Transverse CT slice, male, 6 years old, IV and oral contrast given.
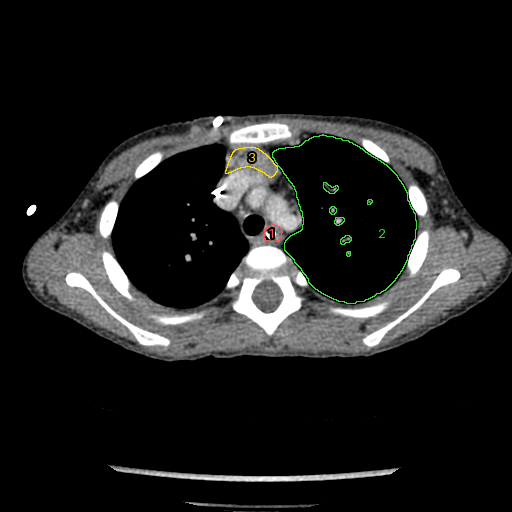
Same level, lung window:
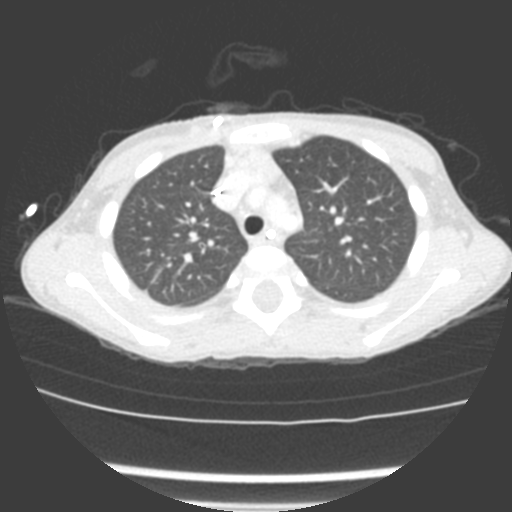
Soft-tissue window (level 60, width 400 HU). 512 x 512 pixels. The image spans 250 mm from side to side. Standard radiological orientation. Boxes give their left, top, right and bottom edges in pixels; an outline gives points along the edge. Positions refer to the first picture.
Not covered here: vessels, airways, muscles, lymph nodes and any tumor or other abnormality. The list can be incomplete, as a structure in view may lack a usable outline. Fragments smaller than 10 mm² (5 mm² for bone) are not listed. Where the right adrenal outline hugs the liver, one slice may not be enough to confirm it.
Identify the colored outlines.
1: esophagus
2: left lung
3: thymus
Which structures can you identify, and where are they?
- Vertebral canal: left=252, top=280, right=283, bottom=312
- Right lung: outline (215, 144) (222, 146) (225, 154) (223, 170) (209, 192) (211, 201) (235, 219) (240, 235) (247, 241) (247, 250) (223, 287) (212, 297) (188, 307) (165, 305) (140, 289) (128, 276) (114, 249) (112, 231) (120, 206) (137, 181) (177, 154)
- Left lung: outline (322, 134) (348, 140) (386, 164) (403, 184) (415, 213) (415, 239) (402, 270) (385, 290) (364, 301) (346, 303) (321, 293) (308, 282) (284, 250) (285, 240) (302, 228) (303, 218) (294, 187) (275, 162) (272, 152) (278, 148) (298, 146)
- Thymus: left=225, top=147, right=277, bottom=177
- Esophagus: left=263, top=224, right=282, bottom=241
- Bone: outline (72, 272) (81, 274) (87, 280) (96, 294) (120, 317) (142, 330) (167, 339) (169, 342) (168, 344) (146, 345) (140, 343) (129, 328) (113, 316) (90, 292) (81, 287) (70, 286) (66, 282) (66, 276); left=99, top=203, right=117, bottom=236; outline (106, 253) (109, 254) (116, 261) (123, 271) (127, 279) (126, 289) (129, 295) (128, 297) (119, 292) (111, 282) (103, 262) (103, 256); left=135, top=154, right=161, bottom=176; left=166, top=317, right=184, bottom=323; left=230, top=124, right=290, bottom=142; left=230, top=276, right=237, bottom=285; outline (282, 276) (287, 276) (289, 278) (294, 295) (299, 300) (300, 306) (298, 309) (287, 315) (271, 333) (268, 333) (251, 318) (236, 311) (234, 306) (240, 298) (243, 281) (246, 278) (249, 278) (259, 280) (254, 286) (251, 295) (251, 300) (255, 306) (264, 313) (271, 313) (275, 311) (280, 305) (284, 295) (274, 278); left=246, top=246, right=285, bottom=268; left=296, top=274, right=304, bottom=284; left=341, top=307, right=380, bottom=316; left=363, top=140, right=388, bottom=161; outline (445, 269) (455, 269) (459, 272) (460, 275) (454, 282) (442, 285) (433, 291) (416, 309) (390, 328) (376, 344) (370, 346) (364, 342) (364, 339) (370, 334) (393, 322) (416, 304) (430, 289) (436, 278); outline (424, 232) (427, 234) (428, 237) (426, 256) (419, 269) (413, 272) (408, 262) (409, 257) (418, 237); left=409, top=187, right=427, bottom=214
- Body surface (skin): outline (230, 114) (357, 116) (386, 122) (415, 134) (437, 155) (453, 189) (471, 215) (510, 246) (510, 280) (474, 307) (428, 333) (398, 347) (362, 357) (248, 356) (164, 361) (125, 349) (93, 333) (49, 309) (30, 292) (24, 279) (24, 261) (28, 251) (64, 213) (102, 161) (119, 144) (156, 126)